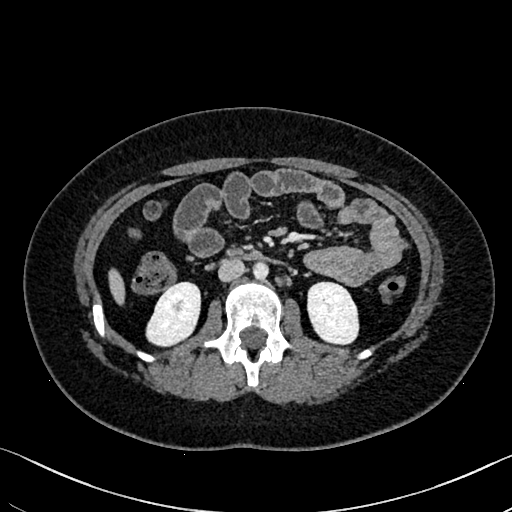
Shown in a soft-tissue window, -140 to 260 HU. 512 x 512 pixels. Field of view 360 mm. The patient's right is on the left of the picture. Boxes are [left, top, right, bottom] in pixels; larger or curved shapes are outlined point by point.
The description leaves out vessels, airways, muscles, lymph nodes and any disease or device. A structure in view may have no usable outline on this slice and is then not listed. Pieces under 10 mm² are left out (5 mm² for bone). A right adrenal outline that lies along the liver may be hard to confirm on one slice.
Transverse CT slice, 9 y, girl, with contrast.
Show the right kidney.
Outline 181,282 190,282 199,290 200,308 197,322 192,333 185,339 165,347 156,345 146,336 146,328 162,294 170,287.
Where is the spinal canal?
At [240, 327, 266, 348].
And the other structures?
- Liver: [109, 266, 124, 305]
- Duodenum: outline 252,250 259,251 263,256 267,258 281,260 287,264 287,266 281,263 271,263 263,260 245,260 241,258 231,258 212,269 207,270 204,268 207,264 216,262 229,256 248,254
- Small intestine: outline 278,168 300,170 332,181 348,202 357,198 377,202 397,222 399,234 406,244 401,260 359,287 351,287 312,271 305,264 304,256 313,250 350,246 369,253 372,249 369,238 372,226 361,222 340,223 334,209 308,192 265,197 252,190 247,200 250,212 244,219 232,217 223,201 217,209 209,212 202,225 217,231 223,246 205,258 197,257 175,235 173,221 178,205 197,184 205,182 221,188 231,172 238,171 249,178 258,172; [297, 201, 324, 229]
- Large intestine: [126, 227, 142, 239]; [131, 250, 177, 294]; [143, 199, 168, 220]; [379, 274, 405, 301]
- Left kidney: outline 322,281 333,282 344,287 357,308 359,328 356,339 350,344 340,345 324,341 312,327 307,311 307,293 312,285
- Bones: [93, 305, 103, 334]; [138, 352, 153, 361]; outline 252,283 264,286 276,295 281,307 279,330 289,345 282,351 279,361 264,360 259,365 258,382 255,386 248,384 246,369 240,361 230,364 224,360 218,347 204,344 217,339 225,331 228,323 226,301 230,292 238,286 with a hole 254,313 258,315 259,325 268,333 266,347 260,352 256,363 248,360 245,351 239,346 238,336 240,330 251,323; [359, 350, 370, 357]
- Skin surface: outline 240,106 265,106 316,114 372,132 403,148 430,168 461,199 477,221 493,268 495,299 491,323 463,377 442,401 423,415 384,433 325,449 175,449 130,437 91,418 62,392 47,370 30,329 23,286 28,246 47,206 89,162 124,138 184,114